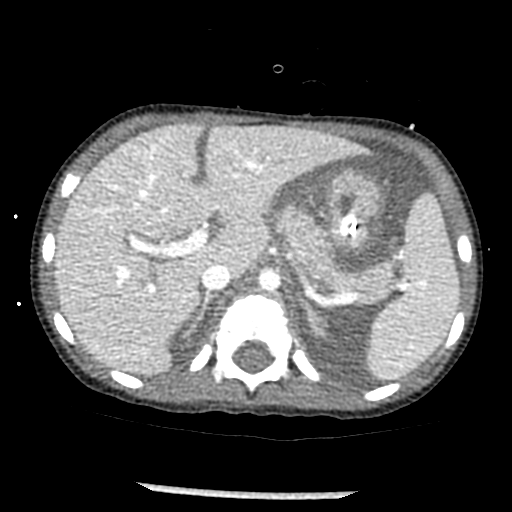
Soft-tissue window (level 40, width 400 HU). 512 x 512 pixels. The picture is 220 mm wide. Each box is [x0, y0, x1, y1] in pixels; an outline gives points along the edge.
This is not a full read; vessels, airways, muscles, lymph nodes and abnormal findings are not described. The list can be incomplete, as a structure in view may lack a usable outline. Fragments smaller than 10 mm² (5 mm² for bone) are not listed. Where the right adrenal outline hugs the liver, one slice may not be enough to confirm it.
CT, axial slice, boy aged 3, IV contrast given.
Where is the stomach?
Outline 339,166 356,166 370,172 380,181 385,194 384,211 370,241 362,251 352,256 342,254 336,247 327,216 326,174.
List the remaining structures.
Spinal canal: [236, 343, 268, 371]
Liver: outline 174,124 202,126 195,140 197,169 191,177 197,185 206,179 206,138 208,131 216,125 309,129 351,140 372,154 331,159 284,182 262,215 269,238 258,256 236,277 232,277 223,264 207,266 199,279 199,302 167,340 172,358 170,368 161,373 139,373 111,366 93,356 70,327 56,291 56,241 70,199 103,156 142,132
Spleen: outline 426,192 435,197 443,216 459,279 459,300 449,329 440,343 405,375 381,379 372,374 365,364 370,329 376,316 408,287 404,271 406,222 414,202
Pancreas: outline 290,206 308,215 324,231 333,247 335,265 342,272 360,272 376,263 389,260 399,280 394,290 377,303 359,305 356,303 359,295 357,291 339,291 313,275 300,261 287,238 276,228 276,214
Right adrenal gland: outline 206,292 211,292 214,295 210,300 204,315 194,329 185,338 180,339 180,336 189,327 198,314 202,304 203,296
Left adrenal gland: [300, 301, 326, 341]
Skeleton: [42, 234, 55, 262]; [54, 313, 73, 342]; [61, 174, 79, 196]; [111, 370, 142, 388]; [190, 344, 211, 371]; outline 253,294 260,294 280,305 287,320 285,326 292,339 287,353 285,375 276,380 262,381 250,389 237,377 229,378 222,374 217,381 214,369 218,361 216,333 227,309 236,300 with a hole 254,338 264,341 276,359 261,372 249,374 232,361 231,355 244,340; [293, 350, 318, 380]; [365, 384, 398, 400]; [446, 313, 463, 346]; [457, 236, 471, 261]
Outer skin contour: outline 157,103 380,118 408,126 432,141 453,167 467,194 479,231 483,262 481,300 473,331 459,358 443,378 416,401 368,419 172,413 121,401 80,381 55,351 34,308 30,254 36,219 55,174 92,132 122,112